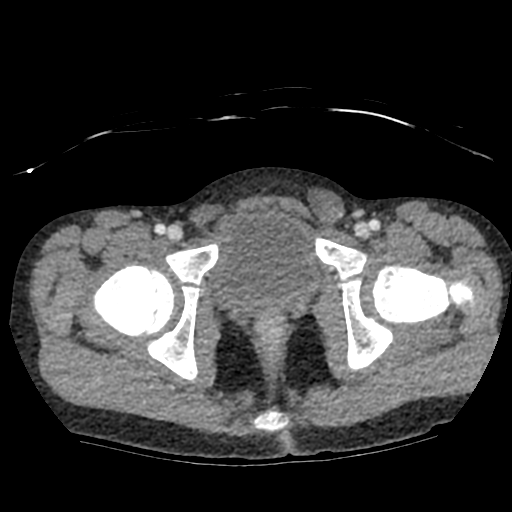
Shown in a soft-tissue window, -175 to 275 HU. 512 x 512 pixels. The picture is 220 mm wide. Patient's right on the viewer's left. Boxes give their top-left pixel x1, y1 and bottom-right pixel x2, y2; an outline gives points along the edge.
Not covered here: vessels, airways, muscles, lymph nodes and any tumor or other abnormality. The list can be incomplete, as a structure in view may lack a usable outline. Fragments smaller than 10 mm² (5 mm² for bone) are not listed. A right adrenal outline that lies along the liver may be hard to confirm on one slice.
CT, axial slice, 7-year-old male, contrast-enhanced.
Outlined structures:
| Structure | Location |
|---|---|
| Right femoral head | outline [126, 266, 149, 267, 162, 275, 171, 287, 173, 296, 171, 312, 165, 323, 153, 333, 145, 335, 122, 333, 114, 329, 94, 309, 94, 298, 98, 289, 110, 276] |
| Urinary bladder | outline [243, 214, 280, 216, 304, 229, 313, 250, 316, 273, 313, 288, 286, 299, 257, 305, 225, 307, 217, 301, 212, 284, 224, 228] |
| Rectum | x1=253 y1=315 x2=286 y2=367 |
| Left proximal femur | outline [387, 266, 414, 268, 441, 278, 448, 286, 454, 282, 461, 282, 470, 288, 472, 297, 468, 302, 460, 305, 456, 305, 453, 301, 444, 311, 427, 319, 411, 322, 388, 321, 379, 314, 372, 291, 380, 271] |
| Other bones | outline [182, 286, 199, 288, 193, 329, 193, 350, 197, 373, 193, 379, 183, 378, 152, 357, 148, 351, 148, 345, 151, 342, 157, 340, 166, 332, 170, 332, 180, 320, 185, 301]; x1=166 y1=244 x2=218 y2=284; x1=254 y1=412 x2=286 y2=429; outline [317, 238, 322, 238, 335, 242, 363, 254, 366, 260, 362, 270, 359, 273, 348, 276, 345, 279, 341, 279, 337, 268, 331, 264, 324, 263, 316, 254, 315, 242]; outline [356, 279, 361, 282, 359, 286, 359, 300, 363, 314, 387, 328, 392, 334, 392, 340, 383, 352, 368, 365, 353, 369, 348, 365, 347, 359, 347, 327, 342, 303, 343, 290, 339, 284] |
| Skin surface | outline [262, 167, 311, 172, 370, 198, 429, 197, 456, 202, 482, 215, 510, 240, 511, 271, 507, 298, 510, 303, 487, 363, 467, 398, 446, 421, 409, 439, 354, 451, 263, 460, 210, 459, 160, 453, 96, 439, 71, 429, 38, 389, 12, 330, 14, 278, 28, 243, 47, 224, 73, 212, 105, 206, 170, 204, 224, 176] |